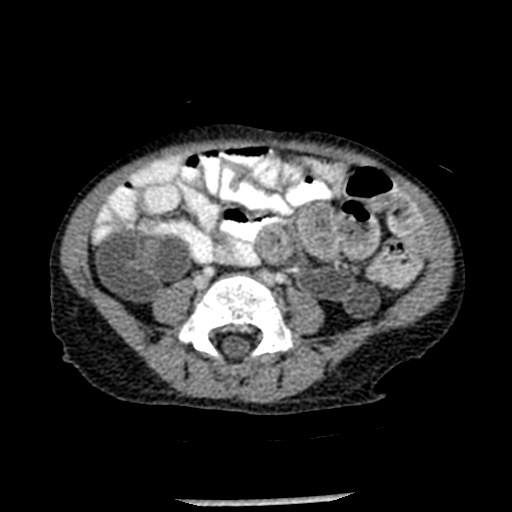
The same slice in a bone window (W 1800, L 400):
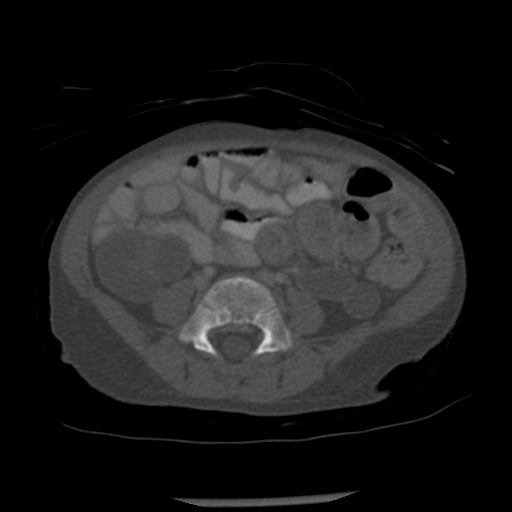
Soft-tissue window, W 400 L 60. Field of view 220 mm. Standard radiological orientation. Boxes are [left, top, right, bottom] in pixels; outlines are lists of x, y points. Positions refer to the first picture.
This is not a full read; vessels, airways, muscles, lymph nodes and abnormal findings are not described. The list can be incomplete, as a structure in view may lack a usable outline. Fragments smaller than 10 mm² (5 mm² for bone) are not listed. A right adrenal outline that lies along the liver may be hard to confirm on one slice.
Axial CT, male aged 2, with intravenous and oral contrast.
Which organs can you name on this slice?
Small intestine and large intestine.
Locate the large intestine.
Outline 316,200 326,201 332,209 332,217 338,234 338,249 335,257 326,263 308,249 301,249 284,264 276,265 264,261 254,246 258,231 267,224 284,226 290,224 303,205; outline 300,155 313,155 330,158 345,162 349,165 346,170 343,186 338,198 335,196 331,188 314,171 307,166 292,159 293,157; [364, 237, 425, 291].
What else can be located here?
Small intestine: outline 246,143 283,149 292,162 313,172 336,200 342,194 351,167 363,163 381,167 419,207 435,243 435,259 420,253 389,226 372,255 360,261 341,259 338,256 340,235 334,209 323,198 303,203 286,224 263,224 253,239 253,250 263,264 252,267 197,263 192,259 190,245 179,235 153,234 134,227 116,228 102,241 91,244 92,224 102,202 115,185 137,166 183,150
Bones: outline 235,276 244,276 269,291 281,321 290,333 290,347 253,355 263,338 263,332 250,322 229,322 213,327 207,338 216,351 216,356 196,349 191,341 180,339 182,328 211,287 219,281
Skin surface: outline 208,122 237,123 272,130 312,129 351,139 415,176 434,193 449,214 459,237 465,270 463,298 457,317 432,348 392,371 371,400 354,406 288,415 140,404 123,401 98,390 65,357 52,326 49,261 56,232 68,207 79,191 114,161 168,133